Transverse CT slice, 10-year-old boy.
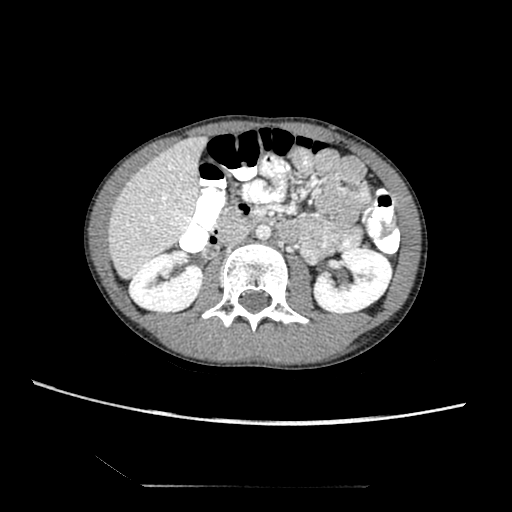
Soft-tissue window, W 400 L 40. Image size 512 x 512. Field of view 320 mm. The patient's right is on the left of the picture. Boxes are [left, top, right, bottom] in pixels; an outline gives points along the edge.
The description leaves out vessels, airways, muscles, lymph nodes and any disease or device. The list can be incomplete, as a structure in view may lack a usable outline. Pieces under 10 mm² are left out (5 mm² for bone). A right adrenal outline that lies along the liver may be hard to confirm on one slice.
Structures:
Liver at outline 189,138 206,139 196,158 198,191 187,228 179,239 148,258 127,278 123,277 112,260 108,242 113,206 129,180 144,165. Right kidney at outline 173,250 185,254 186,257 178,265 160,275 156,281 166,283 186,266 197,266 202,273 202,282 195,298 188,306 175,312 153,311 140,306 129,293 132,278 146,263. Large intestine: outline 264,126 310,136 331,145 316,154 310,148 297,145 287,155 280,155 272,149 266,150 259,160 258,175 254,179 240,181 229,172 226,176 227,203 215,216 203,246 198,251 176,246 188,231 194,214 200,192 198,163 206,143 220,134; [362, 186, 399, 253]. Duodenum at outline 238,202 249,205 255,218 260,219 269,217 281,217 285,218 286,221 283,226 278,229 275,227 271,220 249,227 235,220 225,223 219,228 219,248 217,253 209,259 203,257 202,250 206,244 212,227 217,222 225,208. Small intestine at outline 298,147 309,150 313,156 323,150 336,149 343,156 357,156 366,165 371,201 358,222 371,247 361,244 345,247 310,266 302,256 299,243 287,244 278,235 289,220 312,218 317,214 314,200 322,195 327,177 315,171 306,176 291,171 286,198 280,203 256,204 242,197 242,184 260,177 260,162 266,153 286,158. Left kidney: outline 351,248 367,248 383,255 392,267 391,277 383,293 368,305 350,313 328,311 322,308 314,297 312,289 314,280 320,273 327,271 335,285 349,284 354,277 346,265 342,253. The bones are at outline 247,245 267,246 280,254 287,274 285,301 293,311 307,320 305,323 298,321 285,323 281,319 262,316 253,330 245,316 235,316 227,326 216,315 206,318 202,316 223,297 222,274 229,255 with a hole 245,289 264,289 271,295 272,303 253,314 237,301 237,297. Skin surface at outline 227,115 265,119 303,117 333,124 376,148 399,170 413,190 427,235 423,278 403,318 362,353 334,365 311,370 198,365 174,357 141,337 117,315 101,293 90,271 84,248 86,214 100,183 126,155 149,140 200,120.